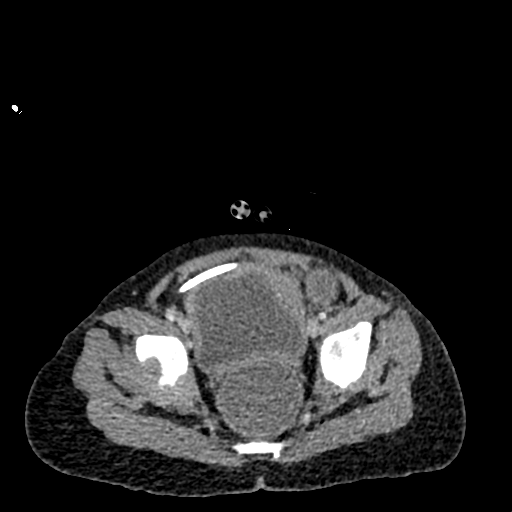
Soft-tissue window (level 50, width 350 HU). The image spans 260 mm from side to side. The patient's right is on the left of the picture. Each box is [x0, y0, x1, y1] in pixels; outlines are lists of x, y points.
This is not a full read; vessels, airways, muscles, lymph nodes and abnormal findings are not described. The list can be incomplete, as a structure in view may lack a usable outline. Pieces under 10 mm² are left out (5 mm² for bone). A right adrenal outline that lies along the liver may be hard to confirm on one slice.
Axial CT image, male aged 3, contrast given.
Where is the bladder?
Outline 247,267 263,270 277,284 306,335 305,353 299,361 275,355 255,356 220,373 206,373 196,364 194,333 186,309 187,291 210,277.
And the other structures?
Small bowel: outline 231,259 257,260 296,275 315,267 328,268 341,279 337,301 331,307 320,309 305,327 272,275 262,267 253,264 215,273 193,283 182,291 179,289 187,278 199,270
Rectum: outline 260,357 283,358 295,365 302,374 305,391 299,415 289,429 271,439 255,440 234,432 222,419 214,400 216,385 228,370 241,362
Bone: [136, 335, 187, 385]; outline 252,442 280,444 281,446 279,454 277,457 275,457 272,451 241,453 235,447 241,444 245,445; [320, 322, 371, 388]
Body surface (skin): outline 258,223 314,240 346,254 397,287 429,320 449,354 463,396 465,431 454,458 439,469 401,477 368,479 306,491 256,491 206,497 147,493 69,475 45,463 32,449 26,434 26,401 37,373 66,336 112,289 166,251 190,240